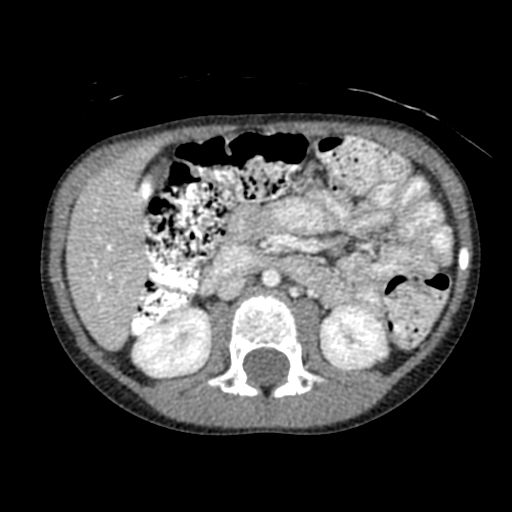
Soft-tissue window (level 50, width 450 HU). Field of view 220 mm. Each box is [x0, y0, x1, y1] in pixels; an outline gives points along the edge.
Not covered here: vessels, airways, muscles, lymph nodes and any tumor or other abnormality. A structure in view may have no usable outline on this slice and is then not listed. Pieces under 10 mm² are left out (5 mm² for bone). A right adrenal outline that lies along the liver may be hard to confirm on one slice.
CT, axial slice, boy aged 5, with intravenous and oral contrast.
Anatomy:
Liver: outline 151,146 155,146 157,151 144,163 135,180 142,214 141,278 124,341 118,348 108,349 89,331 74,303 67,271 70,223 82,191 102,169 130,150; area 21.3 cm²
Gallbladder: [153, 164, 164, 180]
Duodenum: outline 230,244 244,244 249,246 274,260 278,265 277,267 268,266 254,273 226,277 217,283 215,290 211,294 202,295 200,293 200,287 208,275 217,253; area 3.4 cm²
Small bowel: [139, 174, 154, 203]; outline 417,172 427,181 445,221 453,230 454,259 450,265 432,274 407,268 384,276 380,282 383,317 350,301 339,300 331,306 325,305 315,290 286,275 282,271 282,262 285,256 291,255 333,268 340,258 354,251 375,260 382,251 383,243 390,238 389,227 377,229 364,241 340,232 276,233 252,241 229,238 231,219 238,208 279,204 308,179 320,180 334,198 353,207 374,189 404,180; area 29.4 cm²
Large bowel: outline 258,128 302,133 308,141 312,160 307,174 282,200 236,206 229,217 225,235 192,296 135,333 132,319 148,277 145,213 164,183 173,148 190,140; outline 348,133 362,136 409,157 413,170 401,179 374,186 355,204 340,199 327,186 326,174 318,161 317,147 320,139 326,135; outline 403,271 412,271 426,277 445,274 451,279 449,294 437,320 425,337 410,349 399,348 389,338 384,327 386,305 383,284 388,277; area 47.1 cm²
Right kidney: outline 181,307 199,308 207,314 211,334 209,354 195,372 164,378 153,377 133,363 132,346 143,330 170,311; area 8.1 cm²
Left kidney: outline 341,303 368,310 379,320 386,335 389,351 386,362 371,368 347,369 337,367 325,358 320,343 320,326 323,319; area 6.8 cm²
Bone: outline 260,295 269,296 284,305 293,317 295,338 301,347 302,367 321,380 313,380 307,391 280,397 274,395 288,380 290,362 282,351 264,345 247,352 242,361 245,382 257,391 256,394 225,392 219,385 208,382 224,375 231,366 229,345 237,309 244,301; [459, 248, 468, 269]
Body surface (skin): outline 283,113 390,118 419,129 442,149 467,186 478,226 480,270 467,323 443,364 417,392 387,413 346,430 309,435 208,435 178,431 142,419 111,401 80,372 62,347 50,321 42,292 40,256 44,218 52,191 75,158 109,136 196,116